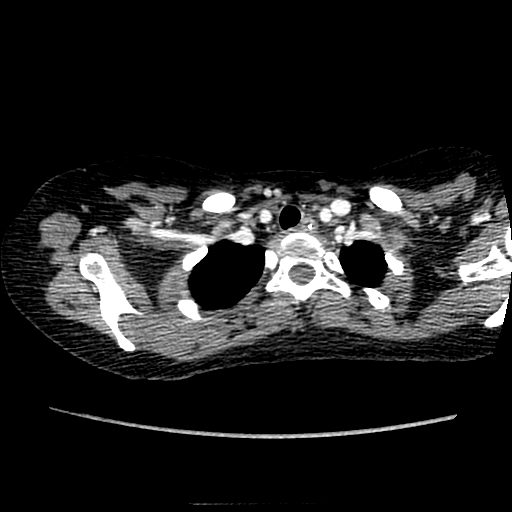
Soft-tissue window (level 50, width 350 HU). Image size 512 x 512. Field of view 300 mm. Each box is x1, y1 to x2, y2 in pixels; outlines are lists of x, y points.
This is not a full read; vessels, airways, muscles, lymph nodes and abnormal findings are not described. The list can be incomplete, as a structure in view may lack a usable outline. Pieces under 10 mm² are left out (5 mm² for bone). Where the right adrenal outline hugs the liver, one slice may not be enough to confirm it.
Axial CT, 12 y, girl, with intravenous and oral contrast.
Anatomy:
Right lung at outline [219, 242, 231, 242, 241, 246, 260, 246, 263, 249, 263, 266, 257, 280, 235, 302, 223, 307, 205, 307, 195, 297, 190, 286, 190, 278, 195, 266]; x1=280 y1=207 x2=291 y2=227. Spinal canal: x1=290 y1=263 x2=314 y2=283. Esophagus at x1=301 y1=217 x2=317 y2=233. Left lung: x1=340 y1=241 x2=385 y2=285. Bones at outline [89, 254, 97, 254, 103, 258, 115, 282, 133, 309, 132, 311, 121, 312, 118, 315, 117, 321, 118, 329, 133, 345, 133, 348, 130, 350, 120, 346, 111, 328, 102, 318, 100, 314, 100, 294, 98, 288, 91, 280, 84, 277, 80, 271, 80, 261]; x1=179 y1=300 x2=198 y2=320; outline [199, 248, 205, 248, 207, 250, 206, 253, 190, 268, 185, 269, 183, 267, 183, 261, 185, 257]; x1=203 y1=192 x2=233 y2=211; outline [300, 233, 315, 238, 325, 252, 330, 252, 337, 258, 341, 268, 339, 271, 332, 270, 325, 262, 322, 263, 323, 267, 347, 285, 349, 289, 347, 296, 334, 289, 322, 287, 314, 290, 304, 299, 297, 299, 289, 292, 281, 290, 270, 291, 267, 289, 268, 283, 278, 269, 276, 264, 273, 267, 266, 264, 266, 253, 269, 251, 273, 252, 280, 260, 285, 257, 299, 259, 288, 271, 289, 278, 294, 283, 305, 285, 314, 277, 315, 270, 306, 261, 314, 260, 319, 256, 315, 248, 309, 246, 298, 237, 282, 246, 282, 241, 285, 237, 290, 234]; x1=367 y1=288 x2=387 y2=307; x1=370 y1=187 x2=400 y2=211; x1=385 y1=254 x2=403 y2=274; outline [493, 247, 495, 247, 510, 262, 510, 272, 498, 277, 465, 281, 460, 275, 460, 268, 462, 266, 473, 264, 486, 258]; x1=486 y1=304 x2=505 y2=326; x1=506 y1=234 x2=510 y2=254. Skin surface: outline [438, 146, 463, 146, 484, 154, 495, 167, 510, 209, 510, 306, 491, 350, 477, 359, 456, 363, 308, 359, 229, 367, 178, 381, 133, 381, 89, 365, 65, 351, 16, 308, 1, 286, 1, 233, 45, 182, 81, 166, 150, 154, 236, 173, 264, 170, 351, 172].